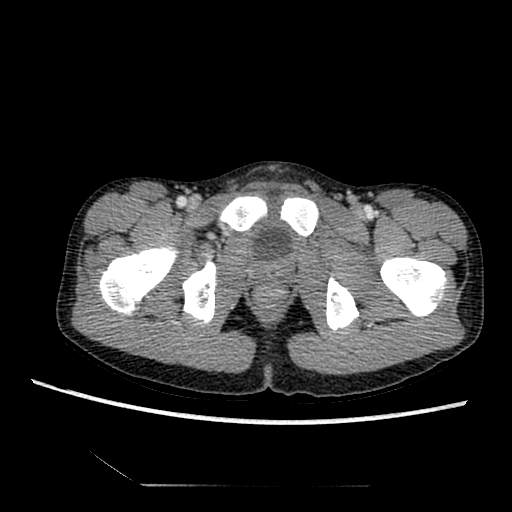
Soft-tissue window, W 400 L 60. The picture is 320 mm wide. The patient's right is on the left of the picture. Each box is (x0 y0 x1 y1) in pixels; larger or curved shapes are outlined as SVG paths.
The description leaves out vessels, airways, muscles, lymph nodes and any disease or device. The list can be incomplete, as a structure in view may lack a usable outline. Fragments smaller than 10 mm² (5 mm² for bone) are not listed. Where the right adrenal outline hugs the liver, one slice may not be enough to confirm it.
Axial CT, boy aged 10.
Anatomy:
Urinary bladder: (247 215 299 266)
Rectum: (252 283 288 315)
Prostate: (249 264 294 280)
Right proximal femur: outline M169 247L174 248L178 255L167 272L139 300L130 313H120L104 300L100 289V279L113 260L153 248L165 249Z
Left proximal femur: outline M395 257L425 260L443 270L446 276L445 291L438 304L428 314L423 316L415 315L383 280L380 273L381 267Z
Other bones: (182 261 216 323); (220 196 266 231); (281 197 318 236); (325 278 358 330)
Skin surface: outline M271 160L307 166L346 184L371 186L405 182L430 186L450 196L469 217L481 246L483 320L474 342L452 359L392 387L345 397L316 398L276 393L211 395L174 389L126 375L87 354L64 336L58 326L56 303L68 237L79 210L99 188L115 180L140 176L202 180L246 164Z